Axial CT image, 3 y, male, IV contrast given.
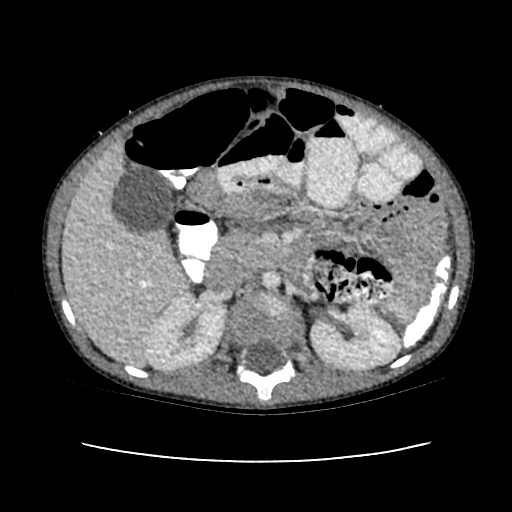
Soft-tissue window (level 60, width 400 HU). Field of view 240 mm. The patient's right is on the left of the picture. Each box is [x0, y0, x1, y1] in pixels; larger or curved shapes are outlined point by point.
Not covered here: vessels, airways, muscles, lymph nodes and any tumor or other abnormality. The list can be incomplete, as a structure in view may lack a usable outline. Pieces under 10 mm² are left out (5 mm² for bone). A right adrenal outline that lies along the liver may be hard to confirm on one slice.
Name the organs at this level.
Vertebral canal, liver, gallbladder, pancreas, duodenum, small bowel, large bowel, right kidney and left kidney.
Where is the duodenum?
Outline 288,243 302,244 308,256 306,268 301,277 296,281 284,279 276,271 268,270 255,279 238,285 211,287 205,282 206,267 210,258 215,254 223,254 247,266 262,267 271,263 280,247.
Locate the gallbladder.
Outline 130,169 152,170 159,174 169,186 173,197 173,209 164,228 147,233 137,232 127,229 113,216 110,209 112,187 118,177.
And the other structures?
- Vertebral canal: [244, 339, 284, 372]
- Liver: outline 119,139 122,140 122,168 108,191 109,215 131,233 152,235 164,232 189,286 169,299 143,330 139,340 143,367 117,361 93,342 76,317 62,273 63,230 74,193 95,160
- Pancreas: [218, 231, 277, 265]
- Small bowel: outline 276,85 317,90 370,116 409,144 437,179 449,217 449,244 433,263 426,294 400,328 378,310 391,296 395,285 393,270 380,256 343,246 315,243 303,228 296,225 261,231 242,229 224,221 186,194 188,184 199,170 214,166 254,116 271,110 278,103
- Large bowel: outline 254,84 270,88 276,96 275,104 253,115 221,156 212,165 199,168 184,188 185,196 210,212 219,227 219,238 203,268 203,283 195,285 182,266 174,239 172,219 176,200 172,185 158,170 130,163 124,154 124,140 136,123 193,96 225,86; outline 317,246 336,247 380,259 393,274 390,294 376,306 361,300 351,301 341,307 319,301 312,293 309,280 310,259 313,249; outline 447,253 449,253 451,257 451,277 441,308 425,335 414,345 405,349 400,335 401,330 427,298 430,292 435,263
- Right kidney: outline 208,289 216,292 227,305 223,331 215,351 199,362 178,369 153,369 142,349 142,337 149,326 174,298 188,291 197,298
- Left kidney: outline 354,303 370,306 399,336 401,347 396,357 389,363 362,371 337,370 326,365 314,351 309,332 319,317 334,325 346,340 354,334 344,318 346,308
- Bone: [62, 300, 74, 323]; [125, 366, 147, 377]; outline 288,362 291,364 294,374 288,381 276,384 270,392 270,397 265,400 261,399 258,396 258,390 252,384 248,382 243,382 240,379 240,375 238,372 238,368 241,366 245,370 254,372 260,376 265,377 275,371 281,370; [391, 355, 410, 367]; [448, 286, 458, 308]
- Body surface (skin): outline 254,78 288,80 354,96 383,108 411,127 436,151 463,193 470,213 474,244 473,275 463,315 451,340 438,356 389,386 328,403 271,410 232,409 153,396 121,386 95,371 74,350 56,319 44,281 42,233 52,193 71,163 109,127 158,98 194,86